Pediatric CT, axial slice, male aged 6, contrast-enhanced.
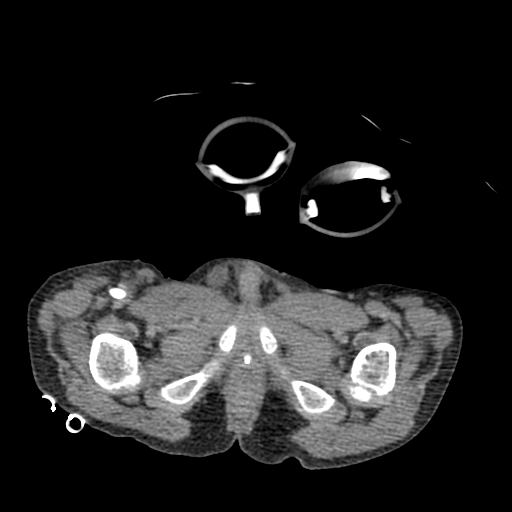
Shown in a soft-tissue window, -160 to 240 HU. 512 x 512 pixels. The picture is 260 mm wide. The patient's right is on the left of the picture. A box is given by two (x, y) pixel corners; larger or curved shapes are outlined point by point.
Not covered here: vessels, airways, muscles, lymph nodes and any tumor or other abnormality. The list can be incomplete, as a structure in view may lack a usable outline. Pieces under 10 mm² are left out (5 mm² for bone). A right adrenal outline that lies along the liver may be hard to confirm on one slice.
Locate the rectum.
Outline (235, 381) (254, 382) (258, 384) (261, 388) (261, 396) (257, 405) (257, 409) (252, 417) (248, 420) (233, 419) (228, 414) (226, 404) (226, 390) (228, 386).
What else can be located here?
Right proximal femur: outline (98, 334) (108, 334) (122, 338) (133, 345) (137, 357) (137, 372) (140, 380) (136, 387) (125, 390) (109, 390) (102, 387) (92, 376) (89, 367) (89, 356) (92, 348) (92, 340)
Left proximal femur: outline (378, 343) (391, 344) (395, 350) (394, 383) (388, 393) (384, 395) (373, 393) (367, 402) (360, 401) (352, 397) (348, 390) (348, 386) (352, 384) (350, 376) (352, 365) (357, 354) (363, 348)
Other bones: outline (197, 373) (200, 374) (203, 379) (203, 382) (191, 398) (187, 401) (183, 403) (175, 403) (166, 399) (162, 395) (162, 389) (169, 384); (220, 326)-(235, 351); (260, 327)-(276, 353); outline (297, 381) (302, 381) (311, 384) (324, 391) (333, 399) (333, 403) (327, 409) (320, 412) (307, 411) (301, 404) (294, 391) (293, 384); (372, 394)-(378, 399)
Skin surface: outline (227, 257) (261, 262) (327, 288) (392, 284) (430, 291) (447, 299) (461, 321) (461, 347) (449, 384) (426, 425) (409, 441) (379, 457) (343, 467) (313, 469) (290, 461) (262, 462) (236, 450) (206, 456) (166, 453) (93, 429) (80, 415) (52, 403) (41, 392) (30, 363) (27, 313) (33, 295) (49, 277) (67, 268) (107, 260) (136, 260) (170, 276) (182, 276) (206, 262)